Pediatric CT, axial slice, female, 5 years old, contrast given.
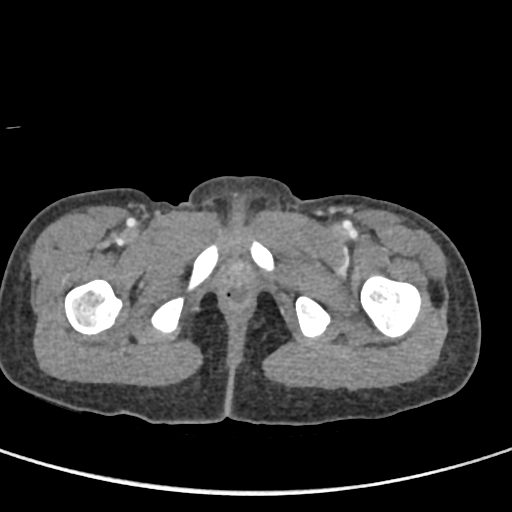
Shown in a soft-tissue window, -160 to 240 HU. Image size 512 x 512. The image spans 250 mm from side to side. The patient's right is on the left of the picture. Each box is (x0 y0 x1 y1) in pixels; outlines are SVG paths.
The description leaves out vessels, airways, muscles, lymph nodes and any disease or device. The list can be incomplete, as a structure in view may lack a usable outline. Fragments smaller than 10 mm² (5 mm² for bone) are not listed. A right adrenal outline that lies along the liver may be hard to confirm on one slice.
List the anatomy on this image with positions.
- Right proximal femur: (65 279 122 335); 5.7 cm²
- Rectum: (222 278 252 312); 2.1 cm²
- Left proximal femur: outline M372 276L407 282L418 291L420 299L419 311L410 328L402 335L390 337L384 334L363 308L360 300L361 290L366 280Z; 6.6 cm²
- Other bones: (152 298 182 331); outline M211 246H213L217 251L216 262L210 272L199 283L192 286L190 282L193 273L194 263L199 255Z; (251 243 273 269); (296 297 329 336)
- Skin surface: outline M223 176L270 178L305 197L357 195L384 200L408 208L436 225L463 258L479 308V354L467 382L444 399L376 419L309 426H268L237 421L165 425L132 417L64 409L22 392L1 377V268L25 227L39 212L67 196L110 188H128L159 200L176 201L200 184Z